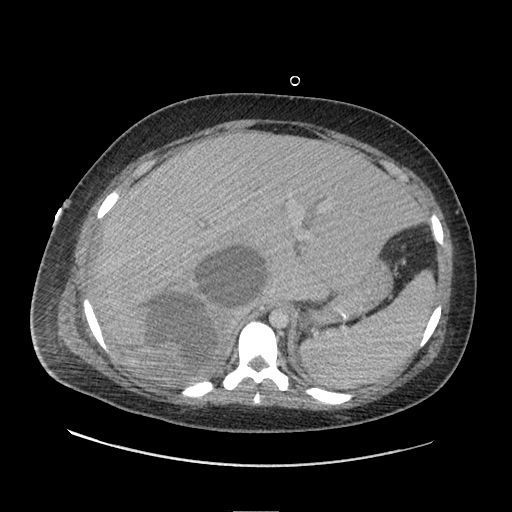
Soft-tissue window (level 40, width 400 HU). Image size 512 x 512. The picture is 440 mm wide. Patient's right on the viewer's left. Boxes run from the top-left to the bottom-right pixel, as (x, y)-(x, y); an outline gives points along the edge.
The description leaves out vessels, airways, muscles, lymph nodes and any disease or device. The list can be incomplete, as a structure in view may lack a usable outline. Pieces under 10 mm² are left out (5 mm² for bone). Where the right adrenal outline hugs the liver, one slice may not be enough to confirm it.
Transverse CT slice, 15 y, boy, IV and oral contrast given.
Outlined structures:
Liver at outline (228, 134) (310, 138) (349, 150) (405, 190) (421, 207) (426, 221) (392, 235) (366, 274) (341, 293) (324, 300) (271, 301) (250, 310) (232, 331) (210, 377) (180, 388) (154, 385) (137, 378) (122, 365) (100, 329) (92, 302) (96, 244) (113, 206) (138, 180) (183, 150). Spinal canal at (249, 357)-(265, 370). Spleen: outline (426, 268) (431, 270) (435, 280) (433, 309) (419, 341) (397, 368) (373, 383) (351, 388) (330, 388) (312, 379) (300, 357) (299, 346) (303, 340) (334, 326) (350, 328) (386, 308) (406, 284). Stomach at outline (378, 259) (384, 261) (392, 275) (392, 288) (386, 297) (366, 312) (346, 321) (320, 325) (312, 324) (308, 321) (305, 314) (307, 310) (318, 310) (327, 302) (353, 288) (369, 273). The skeleton is at outline (85, 300) (87, 300) (92, 307) (93, 314) (105, 345) (104, 348) (96, 339) (89, 326) (84, 310); outline (114, 192) (117, 194) (117, 199) (107, 212) (101, 217) (98, 217) (98, 210) (102, 203) (109, 195); (183, 381)-(212, 396); outline (251, 322) (264, 324) (273, 332) (277, 349) (276, 367) (287, 377) (286, 389) (281, 390) (269, 378) (264, 378) (256, 382) (249, 376) (242, 378) (232, 389) (227, 389) (224, 386) (226, 377) (239, 365) (238, 344) (240, 334) with a hole (257, 355) (260, 355) (269, 364) (267, 368) (259, 372) (247, 365); (254, 394)-(259, 402); outline (312, 388) (319, 388) (333, 393) (345, 394) (349, 395) (350, 397) (349, 399) (341, 403) (330, 404) (316, 399) (307, 392) (307, 390); outline (438, 307) (440, 309) (440, 316) (438, 322) (430, 336) (421, 345) (420, 344) (430, 321) (430, 318) (433, 312); (431, 216)-(443, 243). The outer skin contour is at outline (233, 92) (324, 98) (373, 110) (415, 135) (443, 168) (471, 233) (477, 278) (475, 309) (469, 337) (456, 368) (447, 381) (423, 401) (376, 421) (338, 429) (226, 433) (185, 427) (125, 411) (63, 385) (51, 377) (40, 363) (30, 335) (30, 306) (52, 224) (63, 202) (102, 153) (147, 115) (181, 100).